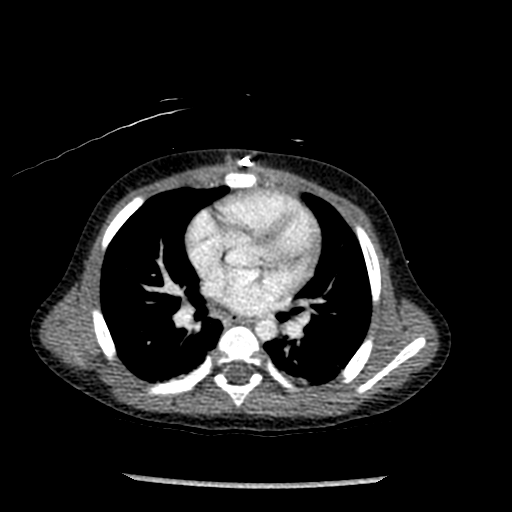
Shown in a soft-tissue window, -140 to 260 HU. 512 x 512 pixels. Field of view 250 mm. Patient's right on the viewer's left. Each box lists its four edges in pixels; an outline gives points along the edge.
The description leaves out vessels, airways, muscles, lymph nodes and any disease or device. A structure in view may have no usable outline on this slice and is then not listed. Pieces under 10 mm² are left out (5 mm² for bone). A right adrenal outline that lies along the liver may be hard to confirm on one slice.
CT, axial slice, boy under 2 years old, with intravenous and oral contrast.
Structures:
Right lung: outline (220, 187) (227, 190) (200, 208) (183, 232) (183, 248) (197, 277) (199, 297) (191, 298) (186, 293) (187, 287) (171, 277) (163, 260) (161, 242) (155, 262) (163, 283) (143, 284) (142, 287) (147, 292) (179, 299) (179, 306) (170, 319) (177, 330) (184, 332) (184, 339) (201, 331) (203, 321) (197, 317) (201, 308) (205, 310) (205, 317) (218, 322) (221, 329) (213, 347) (186, 371) (162, 379) (144, 379) (121, 359) (104, 317) (101, 280) (106, 252) (127, 220) (152, 197) (180, 188) (210, 190)
Heart: outline (252, 188) (293, 196) (309, 210) (320, 230) (319, 254) (309, 278) (281, 307) (263, 314) (225, 309) (205, 297) (200, 290) (200, 277) (185, 245) (186, 229) (199, 212) (230, 194)
Vertebral canal: left=225, top=358, right=250, bottom=384
Esophagus: left=230, top=313, right=255, bottom=326
Left lung: outline (305, 194) (328, 202) (351, 228) (363, 255) (371, 296) (370, 321) (362, 342) (335, 377) (320, 384) (280, 369) (264, 349) (264, 344) (274, 339) (299, 339) (308, 321) (305, 313) (294, 310) (302, 304) (297, 294) (313, 275) (318, 262) (321, 231) (303, 200)
Bone: outline (95, 311) (97, 311) (101, 315) (113, 343) (114, 351) (110, 357) (106, 355) (97, 340) (93, 321) (93, 313); outline (135, 198) (140, 198) (142, 200) (140, 205) (123, 222) (107, 244) (103, 246) (102, 241) (108, 226) (118, 213); outline (208, 357) (210, 358) (211, 362) (209, 371) (190, 389) (165, 394) (151, 392) (152, 388) (159, 384) (165, 384) (174, 380) (182, 380) (189, 376) (197, 370) (206, 361); outline (219, 374) (223, 375) (226, 380) (226, 383) (231, 386) (244, 386) (248, 384) (250, 382) (250, 378) (254, 374) (260, 375) (261, 379) (245, 395) (238, 405) (231, 395) (217, 384) (214, 378); left=219, top=326, right=259, bottom=364; left=226, top=173, right=255, bottom=187; outline (268, 363) (271, 364) (274, 369) (291, 386) (290, 387) (285, 386) (270, 373) (268, 369); outline (368, 340) (371, 342) (371, 349) (363, 367) (351, 380) (348, 382) (344, 381) (346, 378) (343, 372) (346, 366) (360, 347); outline (358, 227) (362, 229) (368, 237) (373, 246) (379, 264) (380, 290) (378, 298) (375, 300) (372, 294) (372, 288) (366, 261) (358, 237); outline (420, 337) (422, 337) (425, 342) (423, 346) (413, 355) (391, 369) (368, 389) (362, 392) (358, 390) (361, 385) (370, 380) (385, 368) (406, 346)
Body surface (skin): outline (211, 148) (243, 148) (304, 156) (347, 172) (374, 194) (393, 224) (416, 281) (441, 313) (449, 330) (446, 359) (426, 385) (389, 411) (330, 427) (297, 432) (215, 431) (148, 421) (116, 411) (64, 381) (43, 362) (32, 343) (32, 320) (64, 273) (84, 226) (103, 194) (123, 175) (150, 160)